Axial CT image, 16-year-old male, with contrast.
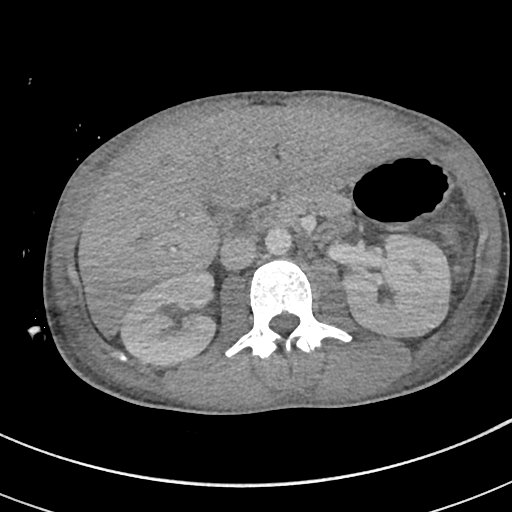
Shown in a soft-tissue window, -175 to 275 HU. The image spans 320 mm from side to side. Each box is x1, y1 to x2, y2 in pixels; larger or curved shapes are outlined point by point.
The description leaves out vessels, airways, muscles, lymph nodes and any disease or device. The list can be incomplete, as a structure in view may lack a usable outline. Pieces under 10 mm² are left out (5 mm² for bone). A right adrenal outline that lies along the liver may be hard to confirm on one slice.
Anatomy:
Liver: outline [266, 106, 307, 107, 367, 116, 422, 133, 437, 147, 424, 153, 403, 153, 376, 161, 363, 168, 341, 189, 284, 195, 274, 193, 240, 210, 205, 202, 203, 208, 219, 236, 218, 247, 208, 265, 176, 273, 146, 288, 125, 309, 116, 332, 111, 337, 103, 335, 86, 301, 79, 267, 79, 247, 86, 220, 112, 166, 132, 147, 166, 130, 218, 114]; about 134.6 cm² on this slice. Right kidney: outline [195, 270, 210, 273, 213, 279, 212, 295, 165, 303, 158, 310, 173, 320, 171, 332, 178, 331, 182, 319, 189, 315, 199, 314, 210, 318, 214, 330, 205, 347, 199, 353, 169, 366, 154, 365, 135, 357, 127, 349, 121, 335, 121, 321, 126, 311, 156, 284]; about 23.1 cm² on this slice. Gallbladder at outline [217, 213, 224, 213, 232, 219, 232, 225, 230, 229, 223, 233, 217, 231, 212, 225, 212, 218]; about 1.3 cm² on this slice. The pancreas is at outline [306, 193, 335, 193, 343, 196, 351, 202, 351, 211, 331, 219, 311, 212, 303, 213, 299, 216, 299, 229, 297, 231, 280, 225, 274, 225, 262, 233, 256, 231, 251, 220, 251, 215, 255, 210, 277, 202, 286, 196]; about 9.6 cm² on this slice. The small intestine is at outline [347, 215, 352, 215, 354, 218, 354, 225, 349, 232, 320, 247, 316, 247, 312, 243, 310, 237, 319, 226, 325, 222, 333, 221]; about 3.2 cm² on this slice. Left kidney: outline [393, 234, 411, 235, 430, 242, 439, 249, 447, 263, 450, 293, 445, 317, 420, 336, 394, 336, 367, 329, 354, 319, 348, 305, 344, 277, 349, 273, 357, 273, 370, 280, 380, 304, 386, 299, 394, 301, 386, 249, 386, 240]; about 28.7 cm² on this slice. Stomach at outline [404, 155, 427, 156, 443, 165, 453, 181, 451, 194, 433, 216, 414, 224, 384, 226, 367, 220, 352, 202, 352, 182, 369, 167]; about 22.4 cm² on this slice. Large intestine at outline [444, 222, 450, 222, 455, 226, 461, 246, 460, 250, 457, 253, 451, 253, 446, 248, 438, 234, 436, 226]; about 2.1 cm² on this slice. Spleen at x1=453 y1=265 x2=461 y2=274. Skeleton: outline [275, 260, 291, 262, 303, 272, 310, 285, 312, 315, 317, 321, 345, 332, 351, 337, 349, 341, 326, 336, 320, 340, 318, 346, 304, 351, 296, 344, 300, 337, 294, 336, 289, 341, 288, 350, 286, 342, 299, 325, 300, 319, 294, 313, 282, 310, 268, 322, 268, 327, 279, 337, 273, 341, 275, 348, 267, 357, 254, 355, 248, 345, 230, 356, 225, 354, 253, 327, 250, 289, 254, 273, 264, 264]. Outer skin contour: outline [250, 90, 335, 90, 386, 100, 444, 123, 481, 159, 501, 197, 510, 234, 506, 297, 485, 341, 454, 372, 419, 391, 373, 403, 208, 415, 145, 407, 125, 401, 87, 383, 62, 358, 45, 322, 42, 280, 52, 218, 74, 171, 104, 142, 152, 114, 196, 98].